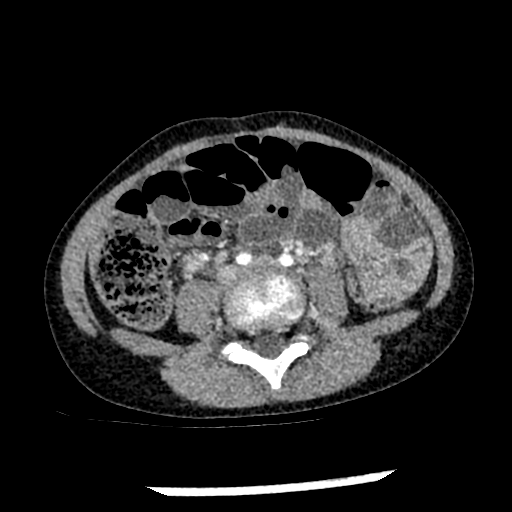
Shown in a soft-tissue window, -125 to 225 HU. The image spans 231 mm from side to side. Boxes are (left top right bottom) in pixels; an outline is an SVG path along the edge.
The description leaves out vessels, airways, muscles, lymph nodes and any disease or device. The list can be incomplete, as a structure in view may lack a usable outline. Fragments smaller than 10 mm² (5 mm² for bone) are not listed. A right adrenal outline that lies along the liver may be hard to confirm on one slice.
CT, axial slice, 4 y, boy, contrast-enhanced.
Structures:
Large bowel: outline M134 186L141 190L150 216L163 233L172 267L173 306L168 320L156 332L140 331L117 321L96 293L87 268L91 241L106 212L123 192Z; outline M304 139H315L324 144L347 148L371 163L373 167L371 184L365 199L356 210L339 216L322 196L304 185L297 164V147Z; outline M347 265L353 268L359 288L363 294L375 305L377 309L376 313L362 312L349 297L346 290V283L343 274V268Z
Small bowel: outline M254 133L278 135L293 142L295 166L303 187L324 200L337 217L358 211L377 178L386 177L394 181L401 197L421 216L432 234L433 260L421 288L405 302L381 310L364 292L351 262L331 268L306 253L296 237H290L275 247L249 249L237 241L233 231L219 243L209 246L182 247L168 241L148 207L142 189L144 178L182 156L233 136Z
Bone: outline M298 342L306 343L308 349L304 354L299 355L289 363L281 376L280 385L278 388H273L270 382L255 368L246 363H236L228 358V354L223 353L225 347L230 343H237L243 349L251 351L265 359L272 360L279 356L291 344Z; outline M276 278L279 279L278 282L281 285L284 283V279L288 283L287 289L293 295V297L288 296L286 298V301L283 302L279 307H275L273 309L274 310H271L266 315L257 316L252 318L251 320H244L245 316L251 315L247 309L248 305L244 303L245 298H250L252 302L257 299L263 304L269 301L270 302L272 300L271 295L268 292V289L272 286L269 283Z
Body surface (skin): outline M270 111L304 112L335 122L402 160L440 194L465 233L473 262L471 301L461 328L435 360L407 379L370 395L312 411L241 419H177L135 411L99 397L84 386L67 366L55 343L46 313V265L62 227L84 198L118 164L159 132L198 118L235 117Z